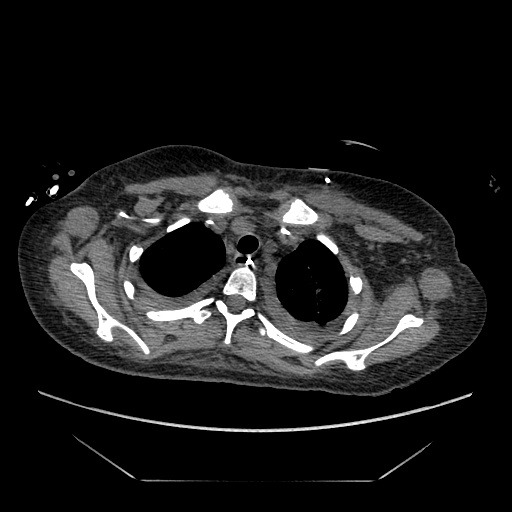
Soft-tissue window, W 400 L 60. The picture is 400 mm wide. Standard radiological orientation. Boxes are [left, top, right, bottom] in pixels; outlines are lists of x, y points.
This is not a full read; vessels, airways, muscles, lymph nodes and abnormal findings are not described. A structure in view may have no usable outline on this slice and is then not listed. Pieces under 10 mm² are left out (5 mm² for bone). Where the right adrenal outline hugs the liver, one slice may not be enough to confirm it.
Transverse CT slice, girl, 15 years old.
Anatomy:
- Right lung: outline 191,222 203,224 220,237 225,247 225,262 219,270 187,293 176,296 164,295 152,288 143,278 140,258 159,239; about 27.5 cm² on this slice
- Spinal canal: [226, 294, 245, 312]
- Esophagus: [232, 255, 259, 270]; about 2.1 cm² on this slice
- Left lung: outline 307,237 318,240 339,259 348,281 346,306 336,319 323,326 296,320 280,305 274,290 277,253; about 31.6 cm² on this slice
- Skeleton: outline 72,264 86,264 90,267 93,272 95,297 97,302 108,315 120,324 111,327 110,340 102,338 97,333 99,322 96,309 90,300 85,284 71,270 70,267; outline 123,326 130,329 146,345 148,349 146,353; [124, 282, 133, 297]; [130, 246, 141, 261]; outline 210,298 212,301 201,308 208,315 200,323 197,323 191,317 157,321 148,316 148,313 152,311 179,310 202,300; [168, 218, 188, 230]; [198, 190, 231, 213]; outline 218,301 221,301 231,314 240,314 247,309 251,309 253,311 252,315 239,321 233,327 229,341 227,343 225,341 227,321 224,315 218,309 216,304 216,302; [224, 268, 255, 299]; outline 261,315 283,334 302,344 309,346 310,349 305,352 296,351 280,343 266,333 262,333 261,331 265,328 265,326 259,317; [283, 200, 317, 224]; outline 407,314 420,318 422,320 421,324 418,326 411,326 403,329 394,337 373,349 363,359 364,366 361,369 350,368 342,359 331,359 320,364 316,363 317,360 323,356 333,352 362,350 383,342 393,332 399,321; [318, 236, 337, 252]; outline 352,314 356,314 357,319 353,326 348,331 343,333 342,329 344,324; [350, 277, 361, 292]
- Outer skin contour: outline 171,145 206,148 247,164 350,172 391,182 417,195 446,220 459,257 484,291 486,312 479,333 464,350 429,375 399,389 371,396 129,375 100,367 75,355 43,329 28,304 18,266 22,230 33,211 52,192 68,192 106,166 153,148